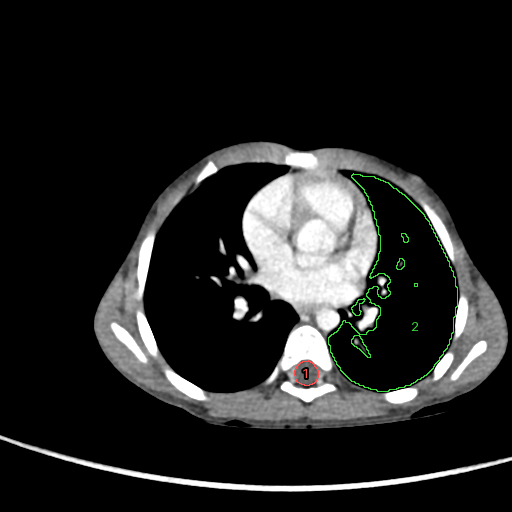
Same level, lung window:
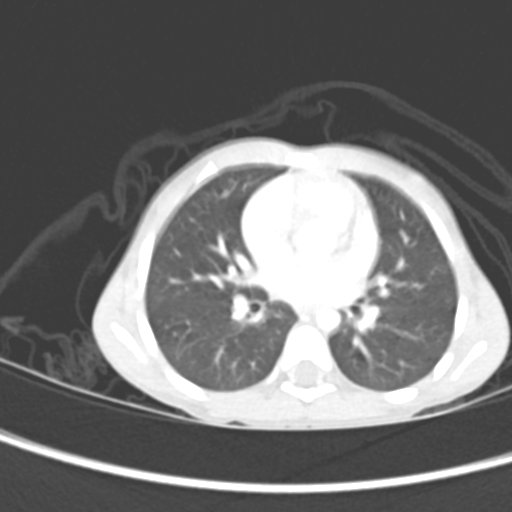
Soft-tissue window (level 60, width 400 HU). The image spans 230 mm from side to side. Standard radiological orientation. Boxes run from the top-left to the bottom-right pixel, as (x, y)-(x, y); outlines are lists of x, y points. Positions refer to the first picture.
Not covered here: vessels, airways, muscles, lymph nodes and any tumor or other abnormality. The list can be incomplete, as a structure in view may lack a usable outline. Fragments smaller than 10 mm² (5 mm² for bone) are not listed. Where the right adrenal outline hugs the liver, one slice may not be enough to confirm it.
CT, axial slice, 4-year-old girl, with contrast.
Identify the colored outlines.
1: spinal canal
2: left lung
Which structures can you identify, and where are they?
[{"structure": "spinal canal", "location": ["(294, 360)-(318, 385)"]},
{"structure": "right lung", "location": ["outline (243, 164) (269, 164) (285, 170) (260, 185) (249, 196) (241, 212) (241, 237) (250, 258) (234, 251) (234, 262) (227, 266) (227, 272) (210, 273) (207, 278) (219, 288) (224, 286) (224, 281) (261, 288) (270, 302) (286, 304) (297, 319) (285, 336) (273, 368) (265, 377) (242, 389) (215, 391) (181, 375) (164, 356) (146, 314) (146, 283) (156, 239) (176, 209) (225, 168) with a hole (219, 235) (224, 239) (227, 258) (214, 249) with a hole (237, 293) (250, 300) (253, 312) (260, 307) (260, 301) (266, 304) (266, 316) (262, 322) (241, 325) (231, 318) (231, 304)"]},
{"structure": "left lung", "location": ["outline (353, 173) (388, 182) (424, 214) (449, 261) (457, 287) (453, 332) (447, 348) (426, 375) (410, 385) (388, 391) (377, 391) (351, 381) (336, 364) (328, 344) (328, 337) (343, 320) (360, 334) (376, 326) (380, 308) (369, 302) (366, 296) (369, 288) (377, 286) (377, 293) (382, 298) (390, 293) (387, 287) (390, 280) (386, 275) (379, 273) (369, 277) (378, 259) (380, 236) (372, 206) (364, 190) (351, 177) with a hole (355, 335) (362, 340) (369, 357) (351, 342)", "(351, 298)-(365, 315)"]},
{"structure": "heart", "location": ["outline (308, 170) (328, 171) (348, 180) (363, 196) (375, 227) (377, 243) (363, 288) (355, 299) (345, 305) (299, 301) (267, 287) (256, 275) (258, 264) (244, 235) (243, 215) (255, 194) (286, 174)"]},
{"structure": "esophagus", "location": ["(296, 304)-(312, 313)"]},
{"structure": "bones", "location": ["outline (112, 323) (115, 323) (123, 328) (131, 336) (145, 356) (145, 362) (139, 360) (136, 355) (116, 336) (111, 327)", "outline (150, 235) (153, 236) (153, 242) (149, 256) (147, 272) (141, 295) (140, 297) (137, 297) (139, 287) (137, 277) (139, 252) (143, 242)", "(137, 312)-(156, 355)", "outline (166, 370) (173, 372) (199, 388) (202, 391) (205, 399) (196, 399) (190, 397) (179, 390) (168, 379) (166, 375)", "(197, 162)-(216, 181)", "(281, 325)-(331, 370)", "outline (284, 382) (289, 382) (294, 387) (303, 389) (316, 388) (324, 384) (331, 384) (334, 387) (334, 389) (317, 396) (310, 401) (305, 401) (283, 390) (281, 386)", "(285, 153)-(317, 169)", "(385, 388)-(416, 403)", "outline (424, 205) (426, 205) (433, 211) (443, 224) (452, 244) (453, 259) (448, 254)", "(434, 353)-(453, 379)", "outline (482, 340) (486, 343) (485, 350) (476, 356) (463, 369) (456, 379) (452, 379) (452, 374) (461, 364) (471, 349)", "(455, 297)-(467, 336)"]},
{"structure": "skin surface", "location": ["outline (249, 141) (302, 148) (356, 149) (393, 162) (424, 180) (445, 205) (467, 252) (510, 322) (510, 346) (492, 372) (466, 393) (405, 419) (307, 429) (261, 428) (204, 421) (147, 393) (122, 375) (104, 354) (95, 332) (96, 311) (108, 284) (162, 191) (205, 156)"]}]